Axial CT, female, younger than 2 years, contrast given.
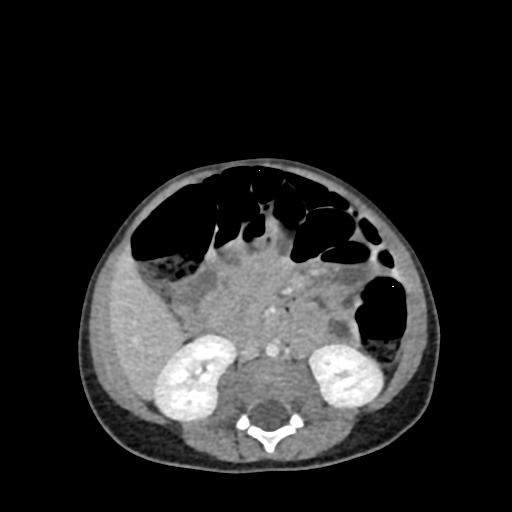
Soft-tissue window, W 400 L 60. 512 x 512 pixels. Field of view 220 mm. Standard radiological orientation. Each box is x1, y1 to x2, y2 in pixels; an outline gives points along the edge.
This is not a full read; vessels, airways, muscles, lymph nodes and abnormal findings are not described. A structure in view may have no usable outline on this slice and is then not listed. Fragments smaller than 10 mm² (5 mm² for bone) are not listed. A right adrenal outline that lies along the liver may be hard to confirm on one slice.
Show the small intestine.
Outline [241, 164, 282, 168, 340, 192, 361, 209, 394, 252, 403, 279, 391, 273, 376, 273, 353, 298, 350, 321, 355, 346, 327, 342, 315, 347, 304, 358, 297, 359, 290, 347, 278, 338, 271, 339, 262, 347, 248, 345, 241, 350, 228, 336, 214, 331, 184, 339, 172, 312, 176, 290, 205, 268, 215, 238, 219, 209, 216, 198, 199, 179, 219, 169].
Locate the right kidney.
Outline [205, 334, 222, 336, 236, 349, 235, 359, 217, 381, 215, 409, 211, 414, 196, 420, 182, 421, 171, 418, 162, 413, 154, 402, 156, 380, 166, 362, 178, 349].
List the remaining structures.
- Liver: outline [125, 250, 135, 272, 171, 315, 182, 337, 181, 343, 161, 366, 153, 382, 150, 398, 146, 400, 134, 391, 124, 375, 110, 332, 109, 294, 116, 266]
- Large intestine: outline [194, 181, 201, 182, 216, 202, 215, 230, 203, 267, 177, 285, 172, 308, 169, 309, 138, 273, 128, 243, 134, 228, 156, 205, 176, 189]; outline [377, 275, 391, 275, 400, 279, 407, 292, 407, 330, 394, 367, 380, 365, 358, 347, 354, 338, 354, 303, 362, 288]
- Left kidney: outline [328, 344, 349, 346, 371, 359, 379, 367, 383, 374, 383, 385, 372, 400, 354, 408, 335, 407, 325, 400, 308, 360, 313, 351]
- Skeleton: outline [295, 414, 302, 421, 302, 425, 300, 427, 296, 427, 293, 433, 281, 438, 275, 444, 273, 451, 271, 452, 266, 450, 264, 444, 261, 441, 250, 435, 248, 433, 247, 428, 240, 429, 237, 426, 237, 423, 242, 416, 245, 416, 250, 426, 257, 427, 265, 432, 273, 432, 284, 426, 289, 425, 292, 416]
- Outer skin contour: outline [272, 158, 306, 164, 338, 178, 373, 204, 415, 253, 431, 289, 439, 322, 439, 357, 427, 406, 404, 433, 387, 445, 360, 457, 313, 469, 220, 473, 166, 465, 141, 457, 125, 449, 106, 432, 96, 418, 82, 385, 78, 365, 78, 330, 92, 273, 108, 245, 138, 209, 174, 178, 203, 166]